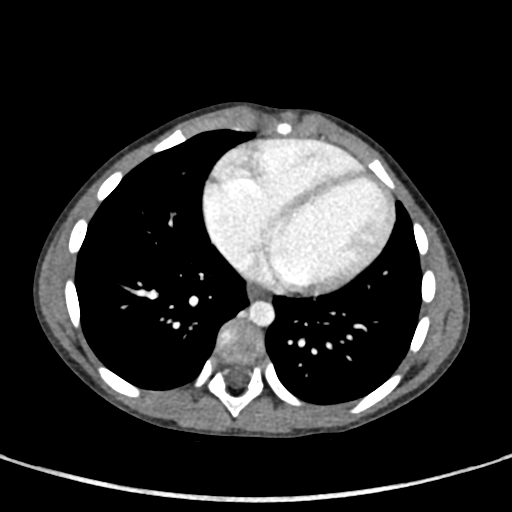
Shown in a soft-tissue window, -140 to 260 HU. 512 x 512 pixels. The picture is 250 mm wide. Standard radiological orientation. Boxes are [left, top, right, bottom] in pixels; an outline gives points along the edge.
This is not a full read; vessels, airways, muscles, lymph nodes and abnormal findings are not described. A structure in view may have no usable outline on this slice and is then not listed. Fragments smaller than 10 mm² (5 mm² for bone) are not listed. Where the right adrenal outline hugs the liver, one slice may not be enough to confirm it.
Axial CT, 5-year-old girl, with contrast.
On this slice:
[{"structure": "spinal canal", "location": ["[226, 365, 249, 388]"]},
{"structure": "right lung", "location": ["outline 217,130 245,132 250,136 226,149 213,162 201,186 199,211 209,243 243,281 247,303 219,326 211,352 192,379 166,389 141,387 113,371 94,352 84,334 76,288 78,255 94,215 125,176 149,158 199,134 with a hole 169,209 178,213 172,230 166,223 with a hole 111,279 131,287 135,287 135,281 139,279 147,289 154,287 158,290 160,296 156,300 139,298 with a hole 192,293 200,298 194,308 187,304 with a hole 161,315 179,319 182,325 178,330 172,330 157,320 with a hole 193,319 200,323 182,341 181,337"]},
{"structure": "left lung", "location": ["outline 398,204 411,223 421,274 421,300 409,346 387,378 364,395 333,403 308,401 293,393 280,380 266,348 268,329 276,319 274,299 278,296 296,300 305,298 315,303 319,298 336,294 352,284 373,265 390,240 398,218 with a hole 355,321 364,322 368,332 354,330 351,325 with a hole 348,332 354,340 340,344 337,341 with a hole 302,335 306,336 306,346 301,350 294,343 289,346 285,342 289,337 296,339"]},
{"structure": "heart", "location": ["outline 272,137 312,138 337,146 371,171 393,199 393,222 380,251 348,280 323,293 291,295 249,280 219,251 206,226 204,191 218,160 243,143"]},
{"structure": "esophagus", "location": ["[248, 285, 266, 299]"]},
{"structure": "bones", "location": ["[65, 281, 79, 326]", "[69, 220, 86, 252]", "[97, 172, 121, 199]", "outline 100,368 104,368 110,371 130,384 138,391 138,394 134,397 116,391 103,379 99,371", "[154, 130, 185, 151]", "[196, 361, 211, 385]", "outline 255,368 258,368 260,372 260,379 262,384 261,390 238,412 237,415 234,416 220,398 210,390 209,384 212,379 219,373 221,374 223,379 225,392 234,398 241,397 248,390 248,385 252,378", "[222, 331, 230, 341]", "outline 270,363 279,382 299,402 298,405 294,405 287,402 274,391 266,377 266,368", "[277, 124, 290, 134]", "outline 394,376 399,376 399,380 390,392 369,407 358,412 352,411 365,397", "[368, 160, 393, 188]", "[411, 317, 429, 351]", "[414, 224, 428, 253]", "[422, 271, 435, 301]"]},
{"structure": "skin surface", "location": ["outline 226,102 316,110 351,124 377,142 398,163 437,216 465,277 469,322 463,344 452,363 429,388 411,401 366,424 335,433 287,438 186,433 153,425 116,407 82,381 50,343 35,310 34,274 44,242 63,209 104,163 129,144 178,116"]}]